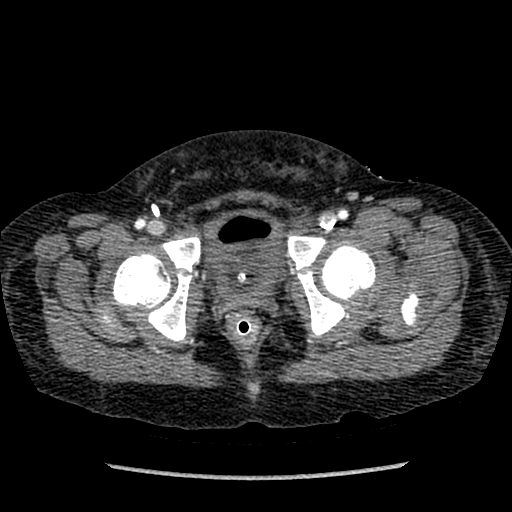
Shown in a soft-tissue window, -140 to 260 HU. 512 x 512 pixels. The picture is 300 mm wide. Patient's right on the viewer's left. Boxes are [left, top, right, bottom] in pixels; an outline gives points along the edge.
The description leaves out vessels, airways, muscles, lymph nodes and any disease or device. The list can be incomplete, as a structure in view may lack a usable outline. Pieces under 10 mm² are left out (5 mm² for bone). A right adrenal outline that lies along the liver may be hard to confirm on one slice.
Axial CT, girl, 6 years old, with intravenous and oral contrast.
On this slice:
The head of the right femur is at outline 140,253 150,254 158,258 164,265 169,277 169,287 164,298 156,306 150,308 130,307 115,298 114,279 119,266 127,257. The uterus with cervix is at [213, 294, 255, 315]. Large bowel: [218, 216, 269, 242]. Rectum: [225, 310, 261, 346]. The bladder is at [228, 260, 257, 289]. Head of the left femur: [322, 245, 375, 298]; [401, 293, 419, 325]. The remaining bones are at outline 178,274 184,276 189,275 191,278 188,284 187,298 185,303 185,335 180,340 174,340 165,336 154,327 148,320 148,315 156,308 166,303 173,296 178,286; [163, 237, 199, 271]; [288, 236, 325, 269]; outline 307,271 312,272 313,283 317,290 323,296 338,303 344,311 344,315 336,324 319,335 317,335 312,329 310,306 304,288 298,277 298,274 303,274. Body surface (skin): outline 246,129 277,130 307,136 345,152 385,178 426,182 451,190 477,207 510,240 510,298 491,355 481,375 470,387 448,399 393,417 352,413 332,423 309,427 280,428 252,423 230,429 189,430 97,415 54,399 36,385 19,352 1,299 1,229 34,204 52,196 106,188 143,162 178,144 207,134.